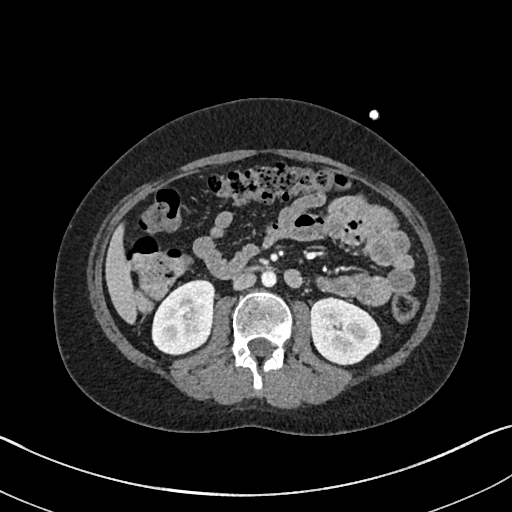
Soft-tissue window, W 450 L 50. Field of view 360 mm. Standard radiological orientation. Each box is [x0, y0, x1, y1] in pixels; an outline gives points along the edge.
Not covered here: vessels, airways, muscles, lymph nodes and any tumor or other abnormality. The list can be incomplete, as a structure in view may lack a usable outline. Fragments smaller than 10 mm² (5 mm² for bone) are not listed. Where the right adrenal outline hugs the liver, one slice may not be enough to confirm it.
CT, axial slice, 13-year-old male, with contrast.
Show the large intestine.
Outline 162,187 180,191 182,221 173,233 156,233 159,247 163,250 179,246 194,261 155,304 153,310 144,314 138,309 135,296 138,276 129,269 126,252 146,233 138,228 136,218 152,204 155,191; outline 277,160 285,161 289,166 333,170 345,174 351,178 351,185 344,191 312,191 285,202 275,199 269,205 249,201 237,206 231,198 214,196 208,189 207,178 210,174 254,164 272,166; outline 396,294 406,294 412,296 418,302 418,308 415,314 406,323 402,323 397,320 393,314 391,303 393,297; 47.9 cm².
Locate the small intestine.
Outline 317,192 324,194 326,201 311,207 308,210 311,213 326,216 333,200 362,192 368,202 383,206 395,215 399,228 409,238 408,253 414,261 410,271 415,277 415,284 410,291 393,292 382,305 368,306 354,297 321,291 316,286 317,275 338,277 366,273 386,277 394,266 378,265 368,254 364,255 364,240 351,246 329,236 308,241 281,238 253,255 233,280 214,276 192,249 195,238 210,233 217,214 228,211 232,214 231,221 213,243 221,256 230,260 238,249 247,244 260,246 267,233 266,225 276,222 285,206; outline 289,268 295,268 299,271 301,275 301,282 298,287 291,287 284,280 284,274 286,270; 54.1 cm².
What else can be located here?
Liver: outline 121,223 123,224 121,245 133,290 136,310 135,320 132,323 127,322 116,309 110,296 106,279 106,259 108,249 114,232; 8.9 cm²
Right kidney: outline 194,280 205,280 213,286 212,322 209,334 203,343 193,349 178,354 165,352 156,346 152,338 154,316 163,301 173,291; 17.5 cm²
Duodenum: [245, 266, 263, 271]
Left kidney: outline 324,298 335,298 352,304 367,313 376,323 380,335 379,342 359,361 351,364 331,361 323,356 314,345 311,332 311,309 317,301; 17.6 cm²
Bones: outline 260,292 271,294 285,304 291,317 291,325 289,336 281,345 283,358 282,364 278,368 267,371 264,369 265,363 279,347 277,344 263,336 254,337 248,341 249,356 255,362 256,372 261,378 261,387 257,389 254,387 253,372 248,367 236,365 236,357 232,348 236,308 240,301 249,294
Skin surface: outline 245,98 285,98 308,102 369,127 423,173 457,224 469,269 469,313 463,346 453,369 437,391 395,421 336,435 298,435 261,427 203,433 167,431 129,421 103,408 75,383 66,369 54,325 54,276 62,239 78,206 98,179 124,153 156,129 196,110